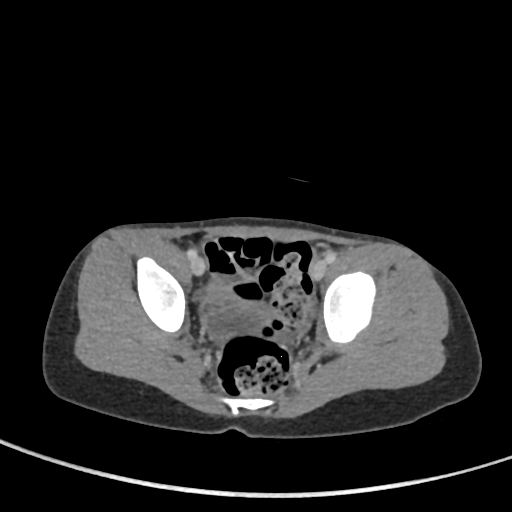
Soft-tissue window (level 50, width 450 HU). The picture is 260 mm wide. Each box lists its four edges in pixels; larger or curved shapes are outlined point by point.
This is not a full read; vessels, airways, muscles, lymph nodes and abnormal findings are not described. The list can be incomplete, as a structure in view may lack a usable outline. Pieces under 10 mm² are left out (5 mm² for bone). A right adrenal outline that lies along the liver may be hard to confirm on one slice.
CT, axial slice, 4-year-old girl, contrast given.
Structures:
[{"structure": "small bowel", "location": ["outline (250, 236) (268, 236) (272, 240) (271, 258) (255, 274) (267, 309) (258, 308) (255, 311) (260, 326) (258, 333) (240, 333) (236, 325) (228, 324) (224, 329) (226, 338) (219, 345) (201, 324) (193, 298) (194, 291) (210, 279) (201, 244) (214, 237)"], "area": "area 15.4 cm²"},
{"structure": "large bowel", "location": ["left=226, top=326, right=237, bottom=336", "outline (277, 239) (303, 239) (316, 257) (312, 271) (311, 325) (300, 343) (293, 348) (261, 334) (261, 328) (271, 323) (272, 316) (257, 273) (271, 262)"], "area": "area 12.5 cm²"},
{"structure": "rectum", "location": ["outline (245, 334) (270, 339) (287, 350) (291, 379) (288, 389) (280, 396) (234, 397) (224, 394) (221, 390) (216, 379) (215, 367) (220, 360) (222, 347) (229, 339)"], "area": "area 10.6 cm²"},
{"structure": "uterus with cervix", "location": ["left=257, top=309, right=270, bottom=324"]},
{"structure": "bone", "location": ["outline (143, 257) (151, 258) (169, 273) (179, 284) (183, 292) (183, 320) (181, 325) (173, 332) (160, 328) (149, 317) (141, 303) (137, 285) (137, 262)", "outline (224, 399) (262, 399) (270, 400) (272, 402) (268, 405) (258, 407) (255, 409) (238, 406) (237, 413) (235, 414) (232, 411) (230, 405) (224, 401)", "outline (359, 271) (369, 275) (375, 287) (369, 322) (350, 341) (333, 341) (328, 334) (323, 313) (327, 289) (339, 276)"]},
{"structure": "body surface (skin)", "location": ["outline (234, 217) (295, 220) (372, 234) (399, 242) (419, 254) (453, 284) (471, 319) (481, 356) (479, 379) (473, 390) (461, 401) (407, 425) (354, 435) (293, 440) (261, 439) (237, 433) (189, 433) (151, 427) (72, 404) (50, 389) (42, 368) (44, 331) (62, 278) (85, 245) (102, 232) (125, 224)"]}]